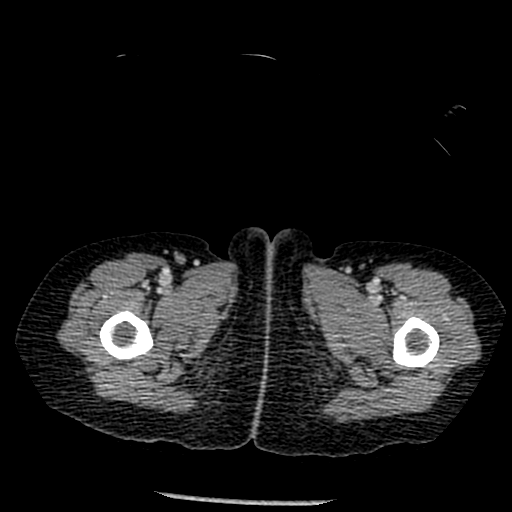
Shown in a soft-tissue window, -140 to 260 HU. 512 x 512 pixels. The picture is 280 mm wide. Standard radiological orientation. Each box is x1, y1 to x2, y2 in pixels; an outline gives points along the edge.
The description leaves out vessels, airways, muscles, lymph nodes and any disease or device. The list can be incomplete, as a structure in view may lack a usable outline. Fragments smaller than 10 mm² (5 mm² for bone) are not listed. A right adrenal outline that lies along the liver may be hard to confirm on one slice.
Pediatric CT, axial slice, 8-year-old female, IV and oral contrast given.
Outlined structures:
Upper right femur: x1=100 y1=312 x2=152 y2=357; area 5.4 cm²
Upper left femur: x1=394 y1=318 x2=438 y2=365; area 4.9 cm²
Body surface (skin): outline [247, 228, 299, 230, 321, 252, 366, 240, 420, 244, 459, 258, 485, 279, 501, 303, 499, 332, 471, 393, 436, 436, 423, 443, 394, 445, 346, 457, 293, 457, 255, 447, 194, 450, 167, 443, 129, 442, 105, 437, 63, 415, 45, 400, 20, 354, 17, 329, 32, 294, 58, 260, 86, 244, 146, 232, 188, 234, 220, 250]